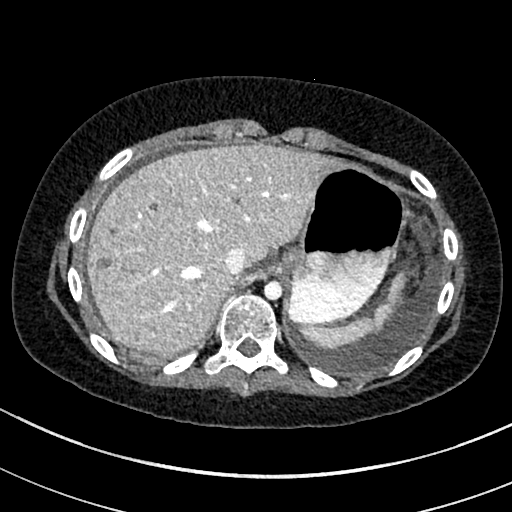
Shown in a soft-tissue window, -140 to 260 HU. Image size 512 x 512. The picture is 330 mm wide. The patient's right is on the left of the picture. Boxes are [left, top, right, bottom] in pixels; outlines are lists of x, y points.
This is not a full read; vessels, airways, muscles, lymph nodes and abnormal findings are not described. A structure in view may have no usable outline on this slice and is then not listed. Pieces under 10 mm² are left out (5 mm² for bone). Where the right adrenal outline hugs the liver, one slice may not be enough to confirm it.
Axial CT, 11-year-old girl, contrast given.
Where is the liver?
Outline 240,145 285,148 343,165 327,169 319,177 303,225 292,243 273,247 265,258 246,268 242,246 234,247 225,254 223,263 235,277 212,322 194,345 166,355 121,341 104,321 89,277 90,237 103,203 129,175 152,161 193,150.
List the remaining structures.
Spinal canal: [240, 338, 258, 356]
Esophagus: [282, 251, 294, 264]
Spleen: outline 398,273 402,273 405,276 399,302 393,315 377,331 350,343 332,348 316,346 301,335 299,330 304,327 340,327 360,317 371,318 374,315 375,309 387,301 392,281
Stomach: outline 338,168 363,170 400,194 404,216 399,241 376,293 359,312 328,324 296,324 287,318 287,298 298,243 318,183 326,172
Bones: [68, 268, 82, 301]; [69, 209, 86, 241]; outline 92,334 103,338 109,344 113,350 113,354 117,360 117,363 103,356 93,346 90,339; outline 127,149 131,150 131,157 111,176 101,179 100,174 106,164 117,154; outline 191,353 195,353 195,357 185,369 174,374 167,374 164,372 164,367 166,365; outline 240,296 255,296 270,307 276,328 273,351 285,363 287,370 284,373 280,373 271,365 262,365 248,373 233,364 226,365 216,373 209,374 206,371 207,361 222,346 218,327 225,304 232,297 235,299 with a hole 246,337 254,339 261,348 255,356 250,358 236,349; outline 311,367 327,374 336,382 336,384 333,387 320,385 312,377 310,371; outline 416,347 419,347 421,349 419,357 400,372 391,375 390,373 398,361 407,352; outline 412,171 418,172 430,183 435,192 435,197 425,195 414,185 410,178; [437, 282, 453, 313]; [443, 229, 457, 259]
Skin surface: outline 205,76 271,76 363,92 413,114 460,154 477,178 491,207 503,268 501,307 493,339 480,364 463,382 411,409 358,423 321,428 232,429 162,419 94,397 40,365 27,352 14,324 12,273 26,212 50,162 82,124 112,102 165,82